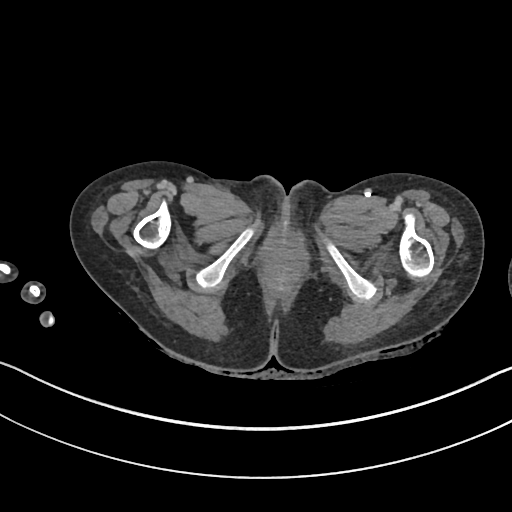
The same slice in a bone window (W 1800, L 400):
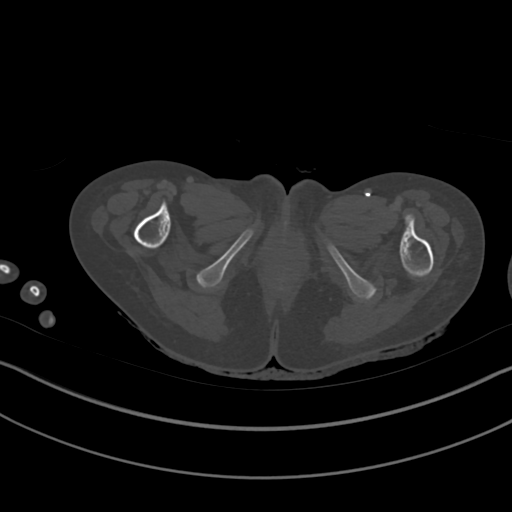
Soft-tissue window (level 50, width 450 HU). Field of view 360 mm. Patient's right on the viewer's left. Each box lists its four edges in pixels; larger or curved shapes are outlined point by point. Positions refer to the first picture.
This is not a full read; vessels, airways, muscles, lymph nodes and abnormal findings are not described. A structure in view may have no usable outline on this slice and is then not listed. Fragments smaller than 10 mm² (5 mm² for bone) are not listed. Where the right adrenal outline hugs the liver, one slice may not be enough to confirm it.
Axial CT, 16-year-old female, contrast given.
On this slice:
- Right proximal femur: outline (163, 200) (165, 200) (170, 216) (170, 230) (167, 238) (160, 246) (156, 248) (147, 248) (141, 245) (135, 239) (133, 232) (135, 227) (141, 220) (153, 214) (159, 208)
- Rectum: outline (279, 257) (286, 258) (290, 265) (290, 272) (284, 278) (276, 277) (272, 271) (272, 264)
- Left proximal femur: outline (410, 213) (415, 216) (415, 233) (419, 237) (424, 238) (429, 243) (434, 256) (432, 270) (427, 275) (421, 277) (417, 277) (409, 273) (403, 267) (399, 255) (400, 241) (405, 230) (404, 217)
- Other bones: outline (246, 230) (251, 230) (252, 233) (250, 237) (230, 260) (221, 279) (214, 285) (203, 287) (196, 279) (197, 274) (223, 255); outline (330, 245) (332, 245) (337, 250) (348, 265) (359, 276) (366, 280) (375, 288) (375, 292) (371, 297) (367, 299) (365, 297) (359, 297) (352, 291) (343, 272) (329, 250) (328, 247)
- Skin surface: outline (150, 161) (174, 162) (228, 180) (269, 176) (281, 184) (286, 194) (305, 180) (331, 190) (343, 190) (383, 174) (406, 173) (433, 178) (460, 191) (479, 215) (483, 230) (483, 259) (479, 276) (467, 299) (442, 328) (412, 343) (374, 355) (305, 373) (285, 369) (273, 355) (264, 366) (250, 373) (222, 372) (209, 365) (192, 362) (145, 336) (90, 277) (72, 244) (70, 217) (81, 192) (109, 172)